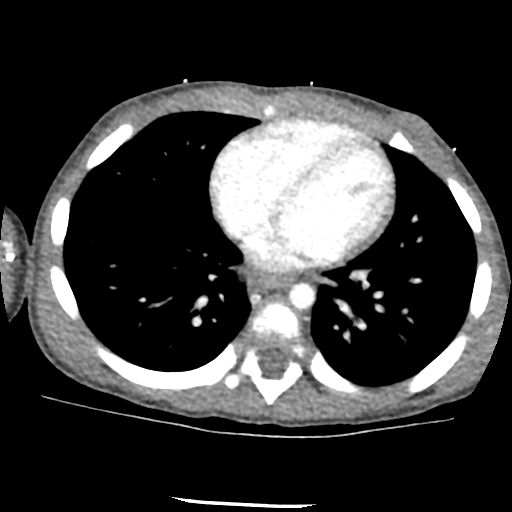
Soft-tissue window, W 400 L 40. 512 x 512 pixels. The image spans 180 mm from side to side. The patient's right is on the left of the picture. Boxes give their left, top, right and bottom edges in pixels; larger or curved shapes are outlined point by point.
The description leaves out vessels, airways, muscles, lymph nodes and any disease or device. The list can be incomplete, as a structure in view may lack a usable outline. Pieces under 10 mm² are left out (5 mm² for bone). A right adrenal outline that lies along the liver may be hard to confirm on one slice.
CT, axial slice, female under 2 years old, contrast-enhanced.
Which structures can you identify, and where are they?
[{"structure": "right lung", "location": ["outline (181, 111) (219, 112) (257, 121) (220, 150) (208, 183) (213, 217) (241, 253) (242, 261) (236, 269) (245, 283) (251, 308) (242, 329) (213, 359) (185, 371) (159, 371) (119, 356) (86, 325) (64, 270) (63, 246) (72, 199) (88, 172) (155, 119)"]},
{"structure": "right nipple region", "location": ["left=114, top=105, right=141, bottom=123"]},
{"structure": "heart", "location": ["outline (288, 118) (338, 122) (367, 133) (381, 147) (391, 167) (393, 207) (378, 235) (341, 265) (307, 272) (259, 272) (247, 263) (242, 251) (215, 218) (210, 198) (210, 177) (218, 156) (235, 137) (256, 126)"]},
{"structure": "esophagus", "location": ["left=259, top=273, right=294, bottom=292"]},
{"structure": "spinal canal", "location": ["left=262, top=349, right=285, bottom=371"]},
{"structure": "left lung", "location": ["outline (387, 148) (412, 156) (451, 193) (473, 237) (475, 274) (465, 316) (451, 340) (412, 375) (382, 385) (364, 385) (345, 377) (329, 363) (312, 336) (312, 313) (321, 287) (331, 291) (340, 286) (329, 275) (333, 270) (348, 268) (347, 278) (359, 287) (359, 294) (371, 286) (368, 277) (374, 269) (350, 264) (381, 238) (396, 213) (396, 172) with a hole (374, 289) (386, 292) (379, 301) (386, 307) (384, 314) (375, 312) (371, 306) with a hole (332, 294) (346, 299) (354, 312) (368, 324) (365, 332) (352, 331) (351, 346) (331, 328) (333, 323) (341, 328) (345, 326) (345, 317) (331, 302)"]},
{"structure": "left nipple region", "location": ["left=394, top=113, right=432, bottom=141"]},
{"structure": "bones", "location": ["left=50, top=266, right=77, bottom=317", "left=51, top=198, right=69, bottom=244", "left=87, top=124, right=132, bottom=168", "outline (230, 344) (233, 346) (236, 356) (235, 362) (218, 381) (210, 385) (198, 385) (182, 389) (152, 388) (135, 383) (112, 368) (98, 353) (98, 348) (100, 348) (129, 364) (147, 370) (185, 372) (209, 363)", "left=225, top=375, right=238, bottom=388", "outline (250, 351) (253, 351) (257, 359) (256, 361) (261, 372) (260, 376) (263, 379) (280, 380) (284, 376) (284, 373) (291, 362) (296, 363) (301, 370) (301, 374) (294, 382) (269, 404) (252, 380) (252, 377) (249, 374) (243, 373) (241, 371) (241, 367) (244, 360) (248, 352)", "outline (274, 305) (287, 308) (295, 316) (297, 320) (296, 335) (286, 337) (274, 330) (271, 330) (268, 333) (265, 331) (259, 332) (253, 328) (254, 320) (262, 314) (269, 306)", "left=311, top=353, right=356, bottom=392", "left=390, top=132, right=412, bottom=151", "outline (460, 336) (464, 336) (466, 338) (465, 343) (459, 357) (451, 367) (433, 383) (420, 390) (411, 391) (410, 384) (414, 378)", "left=448, top=179, right=480, bottom=232", "left=471, top=262, right=492, bottom=317"]},
{"structure": "skin surface", "location": ["outline (196, 81) (311, 85) (342, 90) (415, 115) (446, 143) (477, 186) (510, 251) (510, 257) (507, 257) (510, 269) (507, 303) (510, 310) (501, 324) (487, 362) (466, 393) (445, 405) (411, 417) (335, 427) (268, 427) (173, 415) (135, 405) (72, 379) (50, 361) (26, 323) (1, 305) (4, 299) (0, 282) (1, 217) (24, 217) (33, 213) (76, 147) (110, 110) (136, 96)"]}]